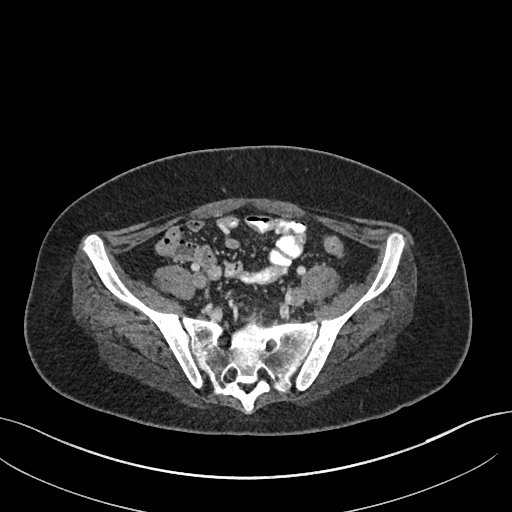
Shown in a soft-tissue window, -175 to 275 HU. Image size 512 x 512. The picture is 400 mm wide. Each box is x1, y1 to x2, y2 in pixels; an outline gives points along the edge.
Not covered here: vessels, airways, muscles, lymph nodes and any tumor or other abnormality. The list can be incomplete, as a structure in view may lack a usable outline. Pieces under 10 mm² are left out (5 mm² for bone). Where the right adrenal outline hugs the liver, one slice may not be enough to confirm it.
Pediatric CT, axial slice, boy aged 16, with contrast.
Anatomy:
| Organ or tissue | Where |
|---|---|
| Small intestine | outline [190, 219, 206, 221, 205, 225, 197, 232, 187, 230, 184, 236, 190, 242, 210, 246, 221, 267, 221, 277, 218, 280, 210, 279, 203, 268, 195, 261, 175, 261, 169, 256, 157, 253, 154, 248, 155, 244, 172, 226, 184, 224]; outline [226, 215, 233, 215, 238, 220, 237, 226, 232, 227, 230, 229, 231, 235, 239, 241, 240, 245, 237, 248, 229, 248, 225, 245, 225, 235, 215, 221, 216, 219]; outline [248, 215, 265, 215, 273, 218, 299, 220, 306, 223, 306, 240, 301, 254, 292, 260, 287, 274, 280, 276, 271, 283, 247, 284, 238, 278, 224, 276, 225, 266, 222, 262, 224, 260, 230, 263, 240, 261, 242, 268, 249, 272, 257, 272, 270, 265, 267, 256, 280, 236, 272, 229, 263, 234, 256, 232, 243, 221, 243, 217] |
| Large intestine | outline [326, 236, 335, 236, 341, 241, 344, 247, 344, 254, 341, 257, 332, 255, 324, 249, 322, 241] |
| Bones | outline [91, 235, 96, 236, 101, 241, 113, 270, 134, 297, 154, 311, 171, 313, 178, 317, 181, 328, 187, 336, 187, 345, 191, 358, 201, 378, 199, 387, 192, 384, 155, 322, 139, 308, 120, 299, 102, 281, 84, 249, 84, 242]; outline [393, 234, 400, 235, 403, 240, 393, 277, 382, 291, 365, 301, 342, 324, 323, 365, 305, 389, 299, 389, 296, 380, 308, 352, 298, 361, 289, 378, 289, 387, 285, 391, 270, 389, 260, 393, 249, 411, 237, 397, 216, 392, 209, 372, 201, 366, 195, 353, 198, 348, 192, 346, 184, 318, 217, 324, 221, 332, 216, 345, 222, 350, 230, 348, 234, 335, 249, 325, 263, 329, 288, 323, 315, 322, 314, 342, 323, 320, 343, 315, 367, 293, 380, 270, 388, 239] with a hole [270, 338, 276, 342, 274, 351, 264, 348] with a hole [232, 365, 238, 370, 238, 376, 228, 384, 221, 377] with a hole [260, 366, 271, 375, 272, 383, 269, 386, 260, 381, 246, 394, 236, 382, 254, 381, 255, 371] |
| Skin surface | outline [233, 146, 297, 146, 336, 154, 394, 178, 435, 209, 459, 247, 471, 305, 471, 336, 467, 352, 455, 374, 436, 393, 384, 417, 338, 429, 271, 437, 204, 435, 151, 427, 103, 413, 62, 395, 42, 378, 28, 352, 24, 315, 40, 247, 54, 221, 87, 192, 137, 166, 175, 154] |